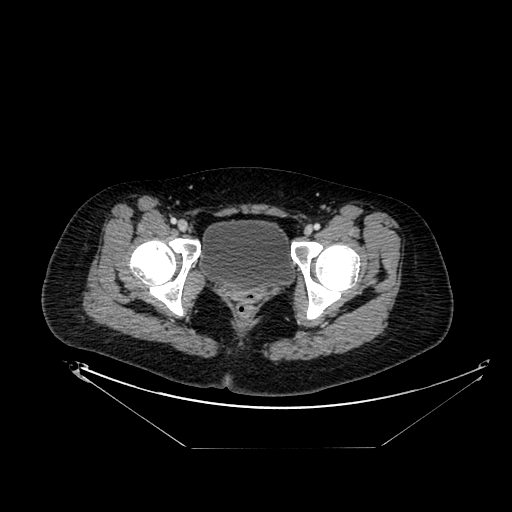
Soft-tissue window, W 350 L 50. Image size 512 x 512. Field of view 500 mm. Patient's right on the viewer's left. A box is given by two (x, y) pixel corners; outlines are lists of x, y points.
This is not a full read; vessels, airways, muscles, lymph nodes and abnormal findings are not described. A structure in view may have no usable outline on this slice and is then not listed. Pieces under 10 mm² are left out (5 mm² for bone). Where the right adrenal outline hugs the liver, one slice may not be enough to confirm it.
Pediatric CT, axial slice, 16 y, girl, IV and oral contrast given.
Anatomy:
| Organ or tissue | Where |
|---|---|
| Head of the right femur | (130, 241)-(175, 285); area 15.0 cm² |
| Bladder | outline (240, 220) (269, 222) (284, 232) (294, 270) (294, 278) (289, 285) (230, 286) (210, 281) (203, 274) (199, 262) (206, 228) (217, 222); area 53.2 cm² |
| Uterus with cervix | (228, 289)-(265, 303); area 4.2 cm² |
| Rectum | (235, 302)-(254, 324); area 3.1 cm² |
| Head of the left femur | (316, 245)-(360, 290); area 15.5 cm² |
| Remaining bones | outline (176, 238) (196, 240) (199, 243) (200, 250) (199, 255) (191, 263) (185, 277) (181, 290) (182, 313) (180, 315) (174, 313) (161, 300) (152, 295) (149, 289) (151, 286) (161, 285) (169, 279) (171, 281) (175, 280) (180, 273) (183, 262) (182, 254) (175, 251) (169, 245) (169, 243); outline (293, 242) (316, 242) (321, 245) (323, 250) (316, 258) (313, 257) (311, 259) (309, 265) (309, 275) (316, 283) (320, 282) (327, 289) (338, 291) (340, 293) (337, 300) (332, 302) (313, 319) (309, 319) (306, 315) (308, 308) (308, 291) (304, 275) (291, 255) (291, 246) |
| Body surface (skin) | outline (230, 166) (259, 166) (299, 172) (390, 196) (414, 209) (435, 237) (451, 285) (453, 316) (444, 338) (427, 351) (370, 377) (303, 397) (258, 399) (241, 397) (217, 387) (177, 383) (98, 353) (75, 349) (52, 333) (42, 312) (42, 285) (52, 252) (67, 223) (83, 203) (119, 182) (161, 180) |